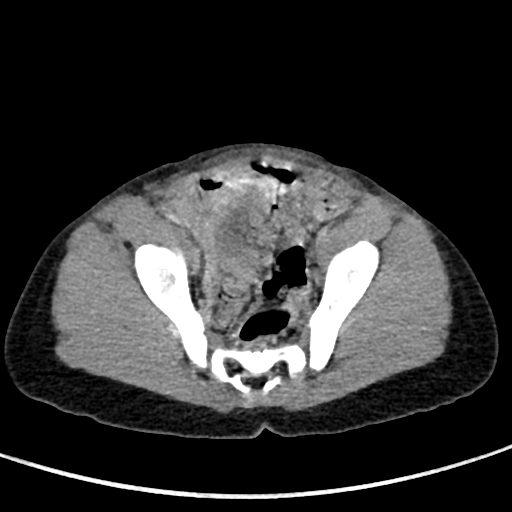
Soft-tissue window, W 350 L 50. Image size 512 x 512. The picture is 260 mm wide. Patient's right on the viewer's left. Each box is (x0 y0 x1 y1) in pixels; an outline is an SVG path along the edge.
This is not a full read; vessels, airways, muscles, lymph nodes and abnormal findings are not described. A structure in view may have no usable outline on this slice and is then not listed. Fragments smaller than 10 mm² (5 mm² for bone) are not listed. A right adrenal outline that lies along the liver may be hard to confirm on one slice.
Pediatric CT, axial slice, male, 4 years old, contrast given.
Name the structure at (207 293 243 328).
Rectum.
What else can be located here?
- Small bowel: outline M246 156H268L305 166L316 171L322 181L307 219L291 227L276 242L249 294V300L225 292L206 298L202 283L206 269L204 252L188 225L158 205L156 192L186 174Z
- Large bowel: outline M328 178L345 184L355 192L356 198L346 211L322 223L311 236L312 297L306 312L283 338L273 344L258 348L233 345L227 334L242 308L251 301V294L277 244L291 229L310 217L316 194Z
- Bladder: outline M248 184L259 186L264 193L263 202L255 218L253 237L249 246L241 255L234 258H223L214 253L210 247L208 240L209 223L214 215Z
- Bone: outline M146 244L165 248L176 255H181L183 259L189 297L203 323L206 340V363L203 367L191 359L180 334L176 331V325L151 300L140 282L135 256L136 251Z; outline M287 346H297L304 355L305 363L299 371L291 373L288 362L284 359H278L265 371L253 373L235 358L230 356L223 358L222 364L226 375L229 378L238 376L241 383L248 388L247 392L238 389L229 381H223L212 370V356L216 350L262 352L264 350H277Z; (264 378 279 391); outline M361 241H366L375 248L377 265L369 284L341 323L327 361L320 369L313 368L310 365V319L322 299L328 267L336 255Z
- Body surface (skin): outline M252 139L275 140L309 148L361 172L432 221L454 242L479 280L495 317L498 353L495 367L486 382L459 401L387 423L330 435L284 437L264 432L257 437L240 440H190L132 433L60 411L21 392L1 364V337L32 269L55 235L106 194L152 168L210 146Z